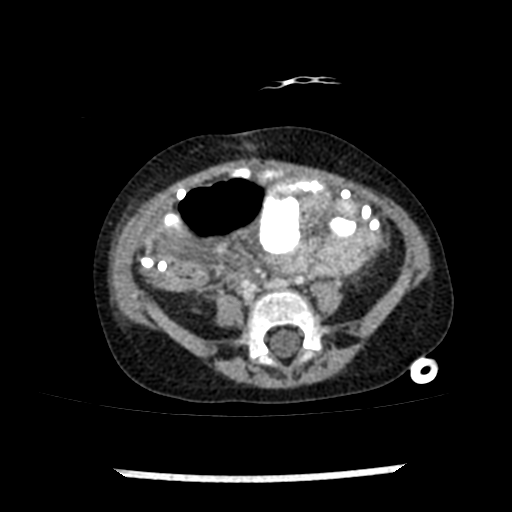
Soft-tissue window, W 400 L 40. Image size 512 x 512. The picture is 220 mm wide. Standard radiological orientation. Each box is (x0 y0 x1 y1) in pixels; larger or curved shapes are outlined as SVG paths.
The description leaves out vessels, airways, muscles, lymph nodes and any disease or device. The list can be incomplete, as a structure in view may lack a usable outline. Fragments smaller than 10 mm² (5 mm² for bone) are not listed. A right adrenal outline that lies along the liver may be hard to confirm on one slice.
CT, axial slice, girl, younger than 2 years, with intravenous and oral contrast.
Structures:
Spinal canal at (270 330 296 356). Small intestine: (141 198 188 255); outline M248 165L278 166L312 174L361 194L385 218L391 236L389 248L355 273L342 278L310 281L301 273L279 275L270 271L239 235L259 219L267 187L251 177L226 174L229 170Z. Large intestine at (137 253 210 292); outline M234 176L251 179L265 188L261 210L256 220L227 237L201 239L193 236L176 215L175 201L191 187Z. Bones: outline M276 291L291 292L303 301L313 319V326L318 334L320 347L316 350L305 348L303 345L305 334L297 325L290 323L275 325L270 327L263 335V343L267 348L266 356L271 360L270 363H267L260 361L259 356L253 358L250 355V332L257 303L266 295Z. Skin surface: outline M278 127L315 130L350 144L391 173L414 196L429 218L441 245L452 294V312L447 328L429 350L413 359L396 377L368 389L292 401L240 398L201 401L151 389L131 377L118 362L98 312L95 256L106 218L138 171L168 148L200 136H234Z.